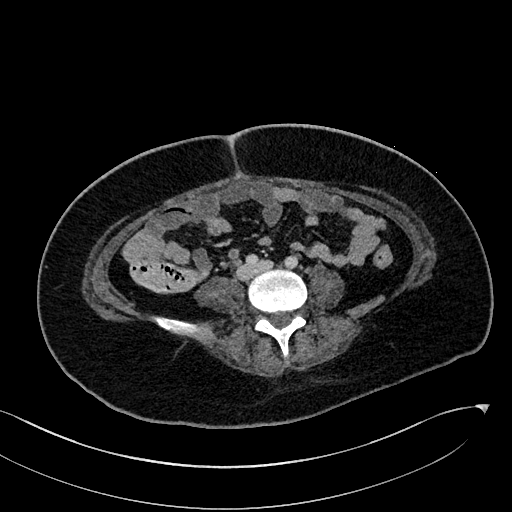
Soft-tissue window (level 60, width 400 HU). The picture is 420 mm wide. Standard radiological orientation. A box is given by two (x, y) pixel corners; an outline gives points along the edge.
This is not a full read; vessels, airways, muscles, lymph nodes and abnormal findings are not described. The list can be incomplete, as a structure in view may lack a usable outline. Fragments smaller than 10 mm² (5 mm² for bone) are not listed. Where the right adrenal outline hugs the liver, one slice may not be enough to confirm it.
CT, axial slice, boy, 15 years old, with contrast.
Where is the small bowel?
Outline (242, 181) (268, 182) (296, 190) (311, 188) (336, 194) (343, 198) (345, 204) (385, 218) (387, 229) (376, 233) (380, 243) (365, 256) (362, 265) (349, 263) (339, 268) (318, 258) (309, 259) (303, 252) (288, 246) (296, 241) (305, 245) (317, 241) (326, 244) (332, 253) (345, 255) (356, 225) (354, 221) (334, 212) (319, 212) (318, 225) (307, 226) (307, 213) (295, 201) (284, 201) (281, 203) (281, 216) (272, 227) (268, 227) (262, 215) (264, 206) (255, 199) (248, 199) (219, 205) (219, 215) (233, 228) (229, 232) (214, 236) (206, 231) (204, 224) (190, 221) (176, 229) (168, 229) (162, 235) (165, 242) (173, 239) (190, 250) (203, 247) (213, 264) (207, 276) (197, 269) (164, 260) (142, 258) (128, 264) (122, 257) (120, 251) (128, 238) (160, 210); (227, 248)-(239, 258); (257, 235)-(272, 245).
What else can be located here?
- Large bowel: (129, 260)-(205, 293); (373, 243)-(393, 269)
- Bone: (157, 319)-(192, 329); (249, 270)-(306, 311); outline (298, 316) (302, 318) (305, 321) (305, 323) (302, 326) (296, 328) (289, 336) (287, 341) (288, 351) (285, 355) (282, 351) (279, 342) (272, 335) (256, 329) (255, 327) (261, 319) (264, 319) (268, 321) (276, 329) (281, 330) (289, 325) (292, 320)
- Body surface (skin): outline (265, 124) (313, 124) (343, 130) (392, 148) (428, 170) (468, 216) (487, 260) (493, 288) (493, 312) (485, 341) (475, 352) (446, 365) (291, 423) (209, 429) (154, 423) (109, 407) (62, 370) (42, 333) (36, 299) (38, 273) (54, 227) (71, 202) (88, 185) (137, 154) (188, 138) (229, 134)